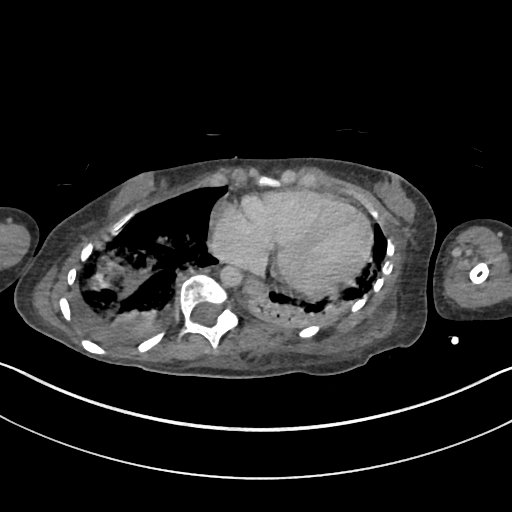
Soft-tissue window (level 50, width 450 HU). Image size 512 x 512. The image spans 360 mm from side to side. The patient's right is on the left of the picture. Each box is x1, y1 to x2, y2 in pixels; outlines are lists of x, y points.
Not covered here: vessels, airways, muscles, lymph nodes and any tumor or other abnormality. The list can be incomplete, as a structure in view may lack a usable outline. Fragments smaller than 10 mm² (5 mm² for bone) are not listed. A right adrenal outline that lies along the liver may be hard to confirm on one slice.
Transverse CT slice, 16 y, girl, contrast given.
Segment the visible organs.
- Right breast: outline [147, 172, 157, 172, 161, 174, 166, 182, 165, 189, 159, 193, 132, 203, 117, 217, 109, 220, 106, 216, 106, 211, 114, 193, 128, 180]
- Right lung: outline [203, 188, 225, 190, 211, 206, 204, 240, 206, 251, 215, 261, 202, 266, 185, 262, 178, 265, 173, 270, 174, 277, 169, 282, 168, 296, 163, 303, 153, 301, 144, 303, 143, 307, 124, 308, 124, 301, 165, 267, 158, 257, 143, 247, 132, 249, 126, 245, 110, 244, 138, 214] with a hole [187, 233, 196, 242, 189, 249, 183, 242] with a hole [164, 234, 172, 239, 174, 249, 152, 241]
- Liver: x1=123 y1=274 x2=136 y2=285
- Spinal canal: x1=192 y1=302 x2=217 y2=324
- Heart: outline [276, 188, 333, 194, 357, 206, 368, 218, 373, 234, 369, 256, 358, 274, 333, 295, 323, 298, 304, 295, 224, 263, 210, 252, 210, 217, 219, 199, 237, 191]
- Esophagus: x1=243 y1=277 x2=263 y2=296
- Left lung: x1=347 y1=289 x2=360 y2=298; x1=374 y1=227 x2=385 y2=261
- Left breast: outline [388, 173, 392, 173, 399, 178, 402, 190, 414, 203, 415, 215, 413, 223, 411, 224, 393, 213, 373, 191, 374, 185, 377, 182, 384, 182, 386, 180, 385, 175]
- Bones: x1=60 y1=298 x2=69 y2=319; x1=68 y1=269 x2=75 y2=284; x1=81 y1=244 x2=91 y2=260; x1=82 y1=340 x2=103 y2=353; outline [129, 214, 131, 215, 117, 229, 114, 229, 115, 226]; outline [158, 334, 162, 334, 162, 336, 157, 343, 145, 351, 142, 352, 139, 350, 138, 347, 140, 344]; outline [197, 275, 204, 275, 211, 278, 223, 290, 225, 299, 219, 303, 207, 300, 197, 302, 189, 313, 189, 320, 192, 323, 211, 328, 217, 323, 218, 317, 226, 309, 228, 309, 237, 319, 237, 323, 219, 337, 215, 347, 201, 333, 184, 331, 187, 328, 180, 301, 181, 288, 185, 281]; x1=260 y1=178 x2=278 y2=184; x1=300 y1=326 x2=318 y2=337; x1=352 y1=298 x2=365 y2=311; x1=374 y1=279 x2=383 y2=291; x1=382 y1=262 x2=391 y2=274; x1=387 y1=241 x2=393 y2=255; x1=469 y1=263 x2=488 y2=283
- Skin surface: outline [296, 157, 343, 160, 392, 172, 413, 185, 429, 203, 437, 235, 426, 271, 428, 317, 419, 336, 409, 345, 376, 355, 354, 369, 334, 375, 286, 373, 245, 379, 165, 375, 84, 357, 32, 328, 18, 312, 12, 294, 0, 290, 1, 206, 21, 210, 41, 231, 48, 232, 98, 196, 143, 172, 218, 158]; outline [478, 219, 511, 225, 511, 317, 483, 321, 449, 319, 440, 315, 435, 307, 431, 285, 434, 261, 452, 229]